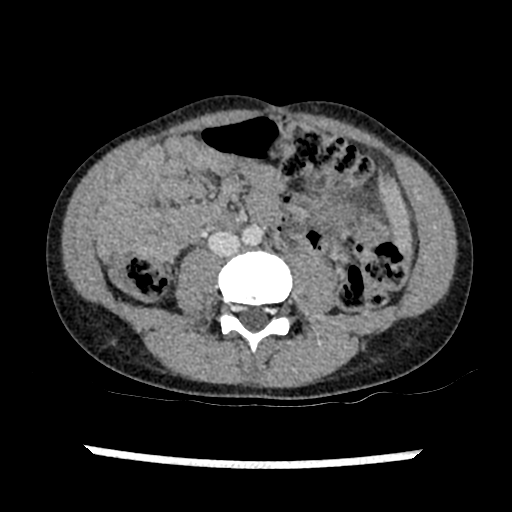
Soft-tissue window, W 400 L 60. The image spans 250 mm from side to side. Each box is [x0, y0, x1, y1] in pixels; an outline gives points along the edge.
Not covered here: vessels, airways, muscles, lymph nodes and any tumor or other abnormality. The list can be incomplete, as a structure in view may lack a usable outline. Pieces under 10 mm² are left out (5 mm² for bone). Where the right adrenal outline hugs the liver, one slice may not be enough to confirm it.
Transverse CT slice, girl aged 4, with intravenous contrast.
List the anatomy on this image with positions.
Small bowel: outline 262,114 273,116 279,124 281,149 275,172 281,179 291,182 289,187 293,191 332,196 370,208 383,219 391,235 369,226 351,225 335,236 329,253 324,256 277,249 261,225 249,223 237,232 213,231 179,252 172,261 128,252 105,267 100,265 92,233 96,213 112,184 150,146 177,134
Large bowel: [107, 254, 178, 303]; outline 277,114 290,116 351,140 363,154 374,160 374,173 360,186 333,194 309,190 300,177 283,178 278,173 283,149 283,129; outline 352,227 368,228 391,238 403,251 411,271 403,287 389,293 390,300 386,304 358,313 344,313 336,304 337,275 332,260 332,248 338,236
Spleen: outline 380,169 388,171 394,177 399,188 411,229 412,247 410,253 404,249 398,239 380,198 377,182 377,174
Bone: outline 253,251 272,254 281,259 287,266 292,285 288,295 282,301 256,305 224,300 218,285 218,276 222,268 232,258; outline 226,314 236,318 248,331 252,333 257,333 261,331 273,319 282,317 287,319 289,327 287,332 283,335 271,333 263,337 257,343 256,348 253,351 249,341 239,332 235,330 230,330 225,334 222,332 220,319 223,315
Body surface (skin): outline 222,95 246,96 270,104 328,101 350,106 376,119 402,138 444,177 465,214 473,262 461,318 447,342 429,360 393,381 344,395 295,401 226,399 175,393 126,377 96,360 71,336 54,305 46,266 50,218 67,181 87,158 117,136 186,104